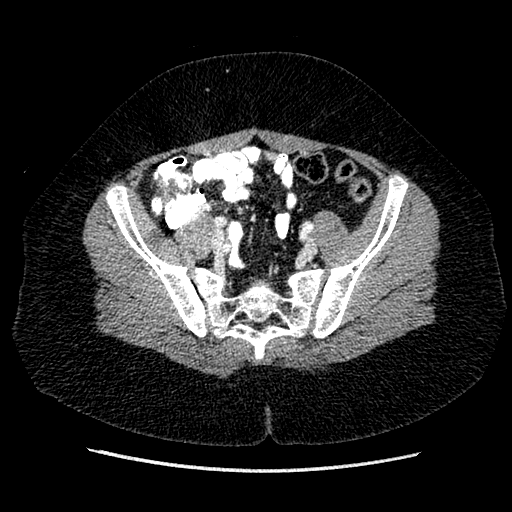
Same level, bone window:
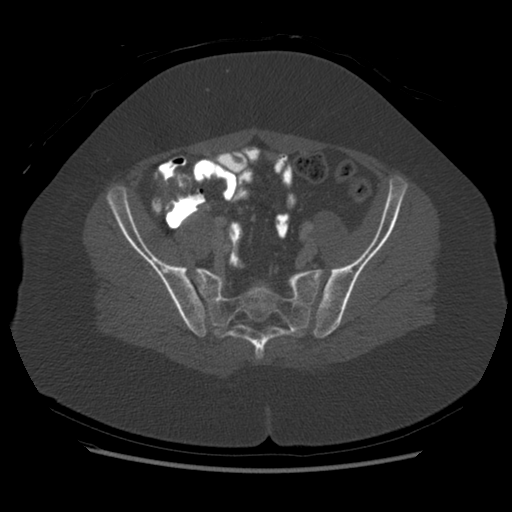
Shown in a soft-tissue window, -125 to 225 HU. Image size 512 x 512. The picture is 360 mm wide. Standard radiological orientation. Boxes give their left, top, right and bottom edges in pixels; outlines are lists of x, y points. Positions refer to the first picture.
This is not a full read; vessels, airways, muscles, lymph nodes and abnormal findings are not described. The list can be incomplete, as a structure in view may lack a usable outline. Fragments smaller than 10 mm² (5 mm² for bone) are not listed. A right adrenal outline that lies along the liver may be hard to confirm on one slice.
Transverse CT slice, 13 y, male, IV and oral contrast given.
Anatomy:
The small intestine is at outline (245, 146) (254, 146) (264, 151) (286, 154) (293, 176) (289, 189) (274, 172) (273, 164) (262, 155) (258, 157) (256, 164) (250, 165) (254, 175) (253, 181) (247, 184) (250, 189) (247, 199) (232, 203) (226, 201) (222, 196) (222, 192) (226, 188) (223, 179) (206, 179) (201, 184) (195, 182) (192, 167) (196, 161) (238, 150); left=227, top=220, right=245, bottom=268; left=275, top=212, right=290, bottom=239; left=286, top=191, right=297, bottom=210; 20.3 cm². Large intestine at outline (175, 155) (186, 157) (186, 164) (179, 169) (190, 177) (190, 186) (192, 188) (202, 187) (205, 189) (204, 196) (206, 201) (180, 226) (172, 229) (167, 225) (162, 213) (158, 215) (152, 213) (150, 204) (155, 192) (154, 171) (162, 162); left=293, top=151, right=328, bottom=183; outline (345, 159) (350, 159) (356, 164) (356, 176) (364, 176) (371, 183) (372, 194) (361, 202) (356, 202) (349, 195) (347, 191) (347, 180) (338, 183) (334, 179) (334, 171) (337, 165); 22.3 cm². Bones: outline (116, 186) (122, 186) (126, 189) (133, 220) (147, 248) (158, 259) (187, 268) (185, 273) (205, 311) (206, 331) (203, 336) (197, 335) (185, 324) (160, 277) (156, 276) (155, 270) (130, 245) (121, 232) (106, 199) (108, 192); outline (196, 268) (203, 268) (216, 275) (222, 276) (223, 284) (220, 293) (224, 298) (229, 299) (226, 301) (221, 301) (218, 307) (214, 304) (213, 307) (209, 310) (208, 302) (200, 293) (198, 288) (199, 284) (195, 278); left=208, top=312, right=233, bottom=327; outline (317, 269) (322, 270) (322, 273) (319, 277) (317, 293) (309, 306) (311, 309) (309, 313) (310, 318) (307, 326) (300, 330) (301, 335) (284, 334) (270, 338) (264, 346) (262, 357) (257, 358) (254, 351) (255, 348) (249, 341) (231, 335) (220, 337) (214, 333) (214, 330) (217, 328) (220, 328) (219, 331) (221, 333) (224, 333) (232, 330) (238, 324) (241, 324) (252, 330) (249, 332) (251, 337) (258, 338) (258, 333) (264, 334) (268, 330) (268, 327) (275, 326) (288, 330) (290, 328) (288, 323) (282, 316) (291, 324) (294, 323) (299, 326) (304, 319) (301, 310) (306, 312) (307, 308) (301, 305) (292, 306) (291, 301) (283, 299) (293, 297) (292, 288) (288, 280) (296, 273); outline (256, 286) (263, 286) (278, 296) (276, 299) (273, 299) (275, 296) (270, 296) (271, 295) (268, 294) (263, 300) (268, 305) (270, 303) (275, 304) (275, 308) (279, 311) (278, 312) (272, 310) (268, 313) (267, 309) (262, 311) (259, 307) (257, 307) (249, 310) (251, 318) (244, 311) (243, 308) (235, 312) (236, 309) (242, 305) (242, 300) (239, 296) (247, 305) (249, 305) (250, 302) (255, 304) (258, 302) (259, 299) (257, 297) (245, 297) (246, 293); outline (396, 176) (401, 178) (407, 187) (395, 225) (384, 244) (358, 276) (339, 325) (327, 335) (317, 337) (313, 333) (316, 327) (316, 312) (330, 270) (351, 263) (370, 244) (380, 222) (389, 180). The skin surface is at outline (268, 51) (307, 54) (327, 60) (355, 75) (424, 136) (483, 197) (493, 221) (505, 308) (497, 338) (481, 375) (458, 398) (415, 423) (375, 437) (333, 445) (282, 445) (274, 441) (263, 441) (245, 448) (186, 445) (128, 433) (66, 407) (38, 388) (14, 338) (13, 322) (23, 270) (22, 229) (28, 211) (100, 124) (154, 77) (201, 58).